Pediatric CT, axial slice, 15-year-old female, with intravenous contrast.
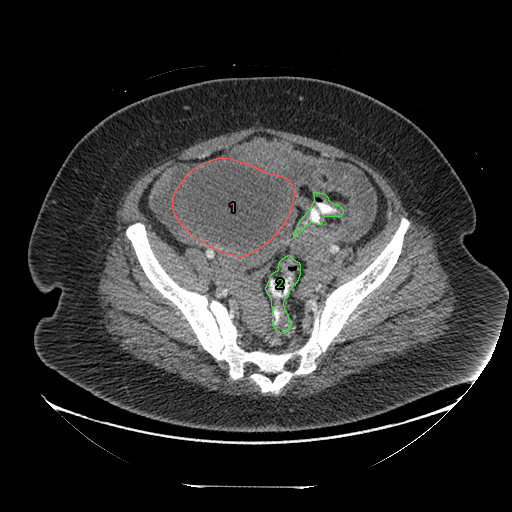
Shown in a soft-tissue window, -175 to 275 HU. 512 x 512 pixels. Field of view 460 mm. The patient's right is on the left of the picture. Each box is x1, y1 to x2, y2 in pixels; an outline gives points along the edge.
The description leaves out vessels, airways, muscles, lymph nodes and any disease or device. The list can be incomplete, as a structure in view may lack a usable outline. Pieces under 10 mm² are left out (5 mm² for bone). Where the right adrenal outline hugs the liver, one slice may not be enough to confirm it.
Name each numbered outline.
1: urinary bladder
2: large intestine
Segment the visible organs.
- Large intestine: outline [287, 255, 299, 262, 300, 275, 295, 285, 289, 290, 288, 296, 283, 302, 284, 308, 290, 320, 290, 325, 284, 333, 280, 333, 272, 324, 273, 314, 271, 299, 267, 294, 265, 287, 269, 280, 269, 276, 278, 269, 279, 261]; outline [314, 192, 325, 194, 332, 203, 340, 206, 343, 209, 343, 213, 339, 217, 325, 216, 321, 224, 311, 222, 293, 238, 293, 234, 299, 220, 309, 209, 314, 200]
- Urinary bladder: outline [216, 158, 230, 158, 285, 177, 294, 191, 291, 208, 282, 227, 263, 246, 243, 256, 219, 251, 197, 239, 180, 224, 172, 209, 173, 194, 187, 173]
- Bones: outline [137, 223, 144, 226, 158, 263, 179, 287, 204, 296, 208, 302, 206, 307, 211, 313, 210, 304, 213, 300, 232, 315, 230, 319, 236, 329, 236, 345, 241, 350, 246, 353, 292, 355, 282, 366, 284, 371, 292, 375, 277, 392, 264, 392, 251, 376, 259, 374, 273, 382, 282, 373, 281, 370, 267, 371, 253, 361, 245, 361, 242, 376, 235, 379, 230, 374, 229, 363, 225, 359, 217, 359, 203, 347, 181, 310, 154, 286, 144, 272, 126, 233, 130, 226]; outline [403, 218, 409, 224, 404, 233, 398, 259, 387, 277, 363, 299, 325, 351, 314, 359, 315, 368, 309, 373, 295, 373, 302, 358, 297, 352, 312, 336, 314, 322, 317, 317, 320, 319, 327, 298, 374, 261, 390, 242]
- Skin surface: outline [254, 76, 304, 76, 358, 90, 413, 122, 449, 162, 475, 210, 475, 226, 466, 246, 474, 257, 501, 279, 508, 292, 494, 349, 472, 383, 431, 395, 344, 429, 310, 434, 311, 431, 297, 432, 306, 435, 294, 436, 289, 436, 295, 433, 221, 434, 229, 436, 225, 436, 169, 427, 118, 409, 66, 380, 40, 359, 34, 345, 35, 329, 55, 308, 58, 298, 54, 292, 43, 291, 36, 286, 29, 270, 27, 252, 45, 196, 74, 146, 107, 116, 148, 96, 206, 80]; x1=232 y1=436 x2=286 y2=437